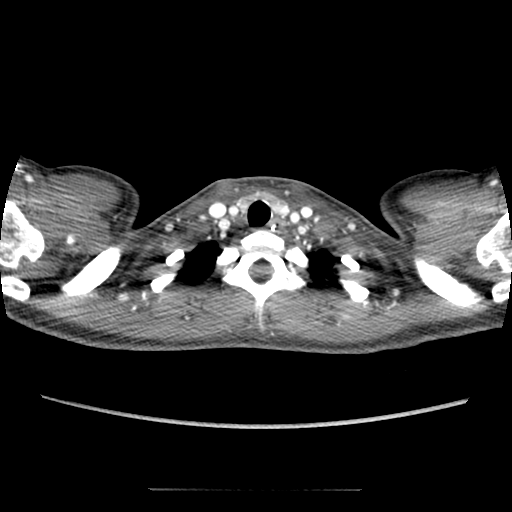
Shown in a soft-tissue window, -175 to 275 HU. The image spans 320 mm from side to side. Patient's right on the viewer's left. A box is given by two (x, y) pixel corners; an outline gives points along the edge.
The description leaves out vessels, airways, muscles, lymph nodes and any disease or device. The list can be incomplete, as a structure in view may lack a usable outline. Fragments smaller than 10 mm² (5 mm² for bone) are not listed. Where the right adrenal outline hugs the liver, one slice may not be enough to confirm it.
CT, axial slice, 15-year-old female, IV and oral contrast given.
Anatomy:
[{"structure": "right lung", "location": ["outline (210, 239) (218, 240) (222, 244) (222, 250) (216, 259) (215, 279) (207, 285) (196, 288) (183, 287) (177, 284) (175, 281) (176, 273) (186, 252) (197, 241)"]},
{"structure": "vertebral canal", "location": ["outline (260, 259) (266, 260) (273, 267) (273, 274) (269, 279) (264, 282) (255, 281) (249, 273) (250, 266) (255, 261)"]},
{"structure": "esophagus", "location": ["outline (274, 216) (280, 217) (285, 222) (285, 228) (280, 233) (264, 228)"]},
{"structure": "left lung", "location": ["outline (320, 250) (325, 251) (333, 259) (333, 261) (330, 267) (331, 274) (328, 277) (325, 276) (323, 278) (323, 281) (319, 283) (312, 277) (310, 272) (310, 262) (313, 256)"]},
{"structure": "bone", "location": ["outline (8, 201) (15, 203) (28, 223) (35, 228) (43, 238) (43, 250) (41, 254) (33, 261) (23, 255) (19, 258) (15, 267) (8, 267) (1, 264) (0, 258) (2, 224) (4, 210)", "outline (6, 276) (12, 276) (17, 278) (28, 287) (29, 294) (25, 299) (17, 299) (6, 294) (3, 291) (2, 280)", "outline (108, 248) (116, 248) (119, 251) (117, 263) (110, 274) (87, 294) (82, 296) (67, 296) (63, 289) (64, 285) (74, 278) (101, 252)", "outline (162, 274) (172, 274) (173, 277) (170, 282) (160, 291) (154, 291) (151, 286) (151, 283) (153, 280)", "(166, 249)-(183, 265)", "outline (260, 230) (268, 231) (283, 241) (280, 256) (284, 263) (294, 270) (303, 284) (294, 289) (280, 289) (274, 292) (266, 298) (259, 311) (255, 307) (255, 298) (248, 291) (224, 280) (225, 267) (220, 265) (217, 260) (225, 248) (236, 248) (242, 255) (244, 251) (241, 241) with a hole (260, 257) (265, 258) (273, 268) (272, 276) (263, 284) (253, 281) (248, 273) (251, 264)", "outline (295, 247) (299, 248) (306, 258) (306, 264) (302, 267) (295, 263) (292, 263) (285, 257) (286, 252)", "(342, 254)-(359, 272)", "outline (344, 280) (354, 280) (367, 290) (368, 293) (365, 304) (352, 300) (349, 293) (344, 287)", "outline (418, 260) (423, 260) (438, 267) (456, 281) (465, 285) (474, 293) (478, 298) (478, 301) (469, 307) (459, 307) (449, 303) (443, 297) (433, 291) (422, 280) (416, 265)", "outline (504, 214) (507, 215) (511, 242) (511, 265) (510, 271) (507, 273) (503, 271) (497, 261) (494, 260) (487, 266) (484, 266) (476, 256) (476, 247) (478, 242)", "outline (505, 280) (509, 283) (506, 291) (506, 297) (501, 301) (496, 301) (492, 294) (492, 289) (498, 283)"]},
{"structure": "body surface (skin)", "location": ["outline (25, 160) (46, 166) (90, 166) (120, 177) (136, 192) (139, 216) (144, 221) (163, 214) (213, 182) (247, 176) (274, 176) (304, 182) (365, 217) (378, 220) (382, 197) (390, 187) (405, 178) (438, 169) (490, 170) (499, 180) (510, 211) (510, 299) (501, 321) (491, 329) (371, 353) (313, 353) (251, 347) (137, 351) (91, 347) (67, 341) (17, 322) (1, 298) (1, 209) (14, 172)"]}]